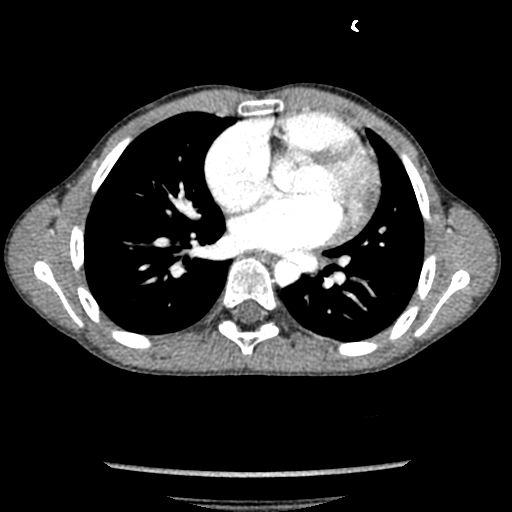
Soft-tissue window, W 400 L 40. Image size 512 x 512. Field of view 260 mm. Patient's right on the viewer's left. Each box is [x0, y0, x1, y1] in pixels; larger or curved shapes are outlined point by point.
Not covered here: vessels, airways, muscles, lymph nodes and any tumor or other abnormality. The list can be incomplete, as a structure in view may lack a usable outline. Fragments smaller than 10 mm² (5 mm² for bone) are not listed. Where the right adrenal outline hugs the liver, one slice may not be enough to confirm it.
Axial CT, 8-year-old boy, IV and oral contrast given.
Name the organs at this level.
Spinal canal, right lung, left lung, heart and esophagus.
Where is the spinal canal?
Outline 246,301 255,302 261,308 261,316 254,323 242,323 238,321 235,317 236,308.
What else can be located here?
Right lung: outline 187,112 201,112 233,121 214,137 203,157 203,180 213,203 221,212 223,231 210,243 201,243 194,231 189,233 186,245 180,239 167,235 159,235 151,241 120,241 128,250 140,246 145,250 157,248 164,252 172,247 173,262 165,268 161,278 163,282 169,278 177,280 187,274 187,262 195,258 221,264 225,279 210,307 192,323 174,331 132,331 118,324 102,308 90,288 84,249 86,222 100,187 124,151 149,129 with a hole 152,179 163,182 174,194 181,179 186,194 196,205 202,205 199,210 202,218 193,222 178,214 162,187 159,184 155,189 151,186 with a hole 144,262 152,265 144,272 138,271 with a hole 155,274 160,277 155,284 143,287 138,284; 53.5 cm²
Left lung: outline 368,131 391,149 409,179 421,216 423,249 417,283 396,317 371,335 345,339 303,325 286,306 282,291 306,276 320,278 319,286 323,290 337,287 362,312 369,310 353,291 342,287 347,282 360,284 371,298 378,297 372,287 373,279 353,275 346,270 352,260 348,253 327,254 353,240 366,227 382,197 380,161 with a hole 384,224 388,228 382,238 387,245 379,248 377,229; 30.2 cm²
Heart: outline 301,114 322,115 336,120 367,143 378,173 375,206 356,233 329,247 290,250 251,242 238,235 218,209 206,180 206,156 214,142 236,124 260,117; 49.7 cm²
Esophagus: [261, 253, 278, 264]
Bones: outline 38,261 42,261 47,264 55,282 61,290 67,303 81,321 82,325 80,326 68,313 57,292 49,284 36,276 34,272 34,265; outline 74,228 82,233 83,239 83,259 82,262 76,268 72,263 70,255 70,239 72,230; outline 79,288 84,289 97,304 97,321 93,320 84,309 78,294; outline 124,140 128,141 125,147 103,180 94,190 92,188 92,182 96,172 107,155 120,142; outline 117,331 138,334 146,339 148,345 144,348 134,348 127,346 119,342 113,336 113,334; outline 224,322 232,323 236,327 236,330 242,333 258,332 262,326 266,324 275,326 278,329 278,332 274,336 256,341 252,346 251,353 245,354 242,352 241,347 236,342 224,335 220,331 219,326; outline 250,258 259,262 269,275 271,291 275,303 275,305 270,309 264,307 253,297 245,298 233,306 224,303 226,287 232,267 237,262; outline 265,100 279,101 282,105 281,111 278,113 264,114 244,114 240,111 240,105 243,102 260,102; outline 351,342 368,342 374,344 375,348 368,353 355,356 344,355 341,353 341,347 344,344; outline 413,307 417,309 412,322 399,337 392,339 392,330 396,322 405,312; outline 404,155 416,169 424,185 428,197 429,217 426,217 420,209 414,187 403,161; outline 461,269 467,272 469,276 468,283 464,287 457,289 453,292 440,306 427,328 420,335 415,335 416,331 428,319 440,298 449,287 452,276; outline 431,257 435,257 434,276 429,290 426,295 422,297 419,293 418,283 423,265
Skin surface: outline 300,82 323,83 351,91 394,118 413,136 445,186 471,206 490,227 499,248 497,279 481,305 459,326 405,361 372,373 343,376 152,375 121,369 98,358 50,325 17,293 1,262 1,248 13,224 27,207 64,179 128,114 162,96 193,86 223,84 262,89